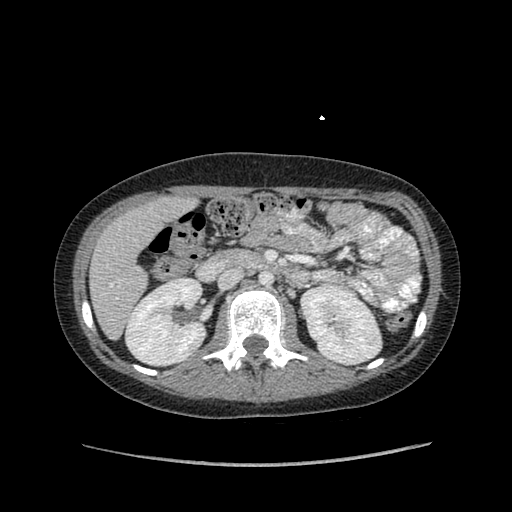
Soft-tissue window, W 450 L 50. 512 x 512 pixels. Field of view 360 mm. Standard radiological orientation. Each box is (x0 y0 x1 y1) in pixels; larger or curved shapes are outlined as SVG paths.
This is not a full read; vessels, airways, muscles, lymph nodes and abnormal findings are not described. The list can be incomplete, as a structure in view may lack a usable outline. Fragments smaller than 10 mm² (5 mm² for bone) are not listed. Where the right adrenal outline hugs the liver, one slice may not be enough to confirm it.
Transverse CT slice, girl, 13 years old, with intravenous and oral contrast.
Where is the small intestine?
Outline M334 202L358 204L379 212L410 233L417 247L422 274L417 300L413 304L388 312L370 304L351 288L312 279L311 273L317 269L331 268L356 276L363 268L372 267V263L362 259L354 243H345L322 254L240 243L256 215L269 216L277 212L302 213L312 226L328 236L337 228L325 218Z; about 48.2 cm² on this slice.
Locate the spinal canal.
At (244 334 266 353).
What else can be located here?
- Liver: outline M160 198H194L197 204L167 222L137 253L135 260L146 273V284L131 308L120 335L111 340L100 325L90 296L89 269L94 248L103 231L119 215Z; about 32.9 cm² on this slice
- Right kidney: outline M179 278L196 280L201 286V294L191 308L175 305L172 310L173 319L180 326L192 320L199 321L205 328L203 339L188 357L177 363L152 365L143 362L134 357L126 345L124 331L128 319L146 295L161 284Z; about 24.6 cm² on this slice
- Large intestine: outline M191 211H200L207 219L204 233L205 255L187 273L166 280L154 279L150 275V270L156 259L148 252V245L168 224Z; outline M262 191L278 192L292 198L299 197L312 201L323 200L328 206L323 212L316 208H312L307 212L277 210L266 214L257 211L252 215L247 229L242 234L229 237L223 235L221 229L211 221L205 210L206 204L217 197H249L253 193Z; (384 309 412 332); about 30.3 cm² on this slice
- Duodenum: outline M232 248L246 249L252 251L258 258V264L253 268H247L242 266L227 267L209 282H204L197 278L195 272L200 264L218 252Z; (281 268 310 283); about 7.7 cm² on this slice
- Left kidney: outline M321 285L343 288L367 306L375 319L382 341L375 356L357 364L341 365L320 352L310 336L300 307V298L308 290Z; about 23.7 cm² on this slice
- Skeleton: (82 302 92 326); (134 365 156 375); outline M251 290L266 291L277 300L279 304V340L288 351L305 356L306 360L294 357L282 366L273 365L272 360L263 353L268 346V341L259 333H252L244 338L242 346L246 353L239 358L240 364L237 368L232 366L228 369L218 357L204 359V356L222 350L227 345L231 337L230 308L232 302L238 296Z; (368 358 383 368); (415 312 426 336)
- Outer skin contour: outline M219 152L295 154L360 164L407 181L429 200L447 224L455 242L459 260V301L443 347L417 379L389 397L352 409L277 418L201 419L161 411L133 401L107 386L82 362L62 330L54 299L56 256L70 223L93 198L126 178L176 160Z